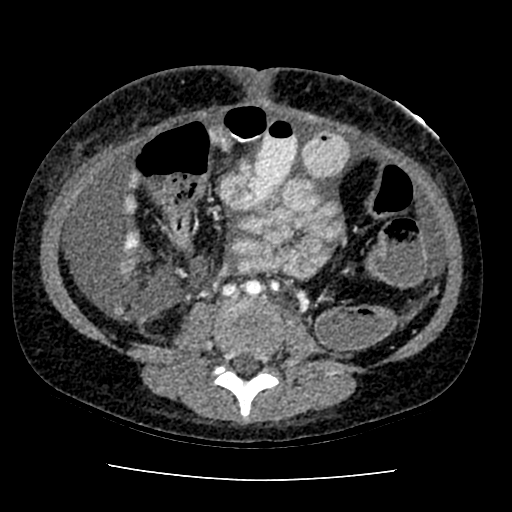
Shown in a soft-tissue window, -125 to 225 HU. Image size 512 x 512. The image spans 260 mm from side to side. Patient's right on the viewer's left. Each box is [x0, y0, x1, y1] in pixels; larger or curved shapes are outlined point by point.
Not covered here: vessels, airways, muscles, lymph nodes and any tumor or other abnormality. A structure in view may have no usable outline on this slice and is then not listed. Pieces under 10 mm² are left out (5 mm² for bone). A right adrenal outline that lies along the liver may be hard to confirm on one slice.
Pediatric CT, axial slice, boy aged 4, IV contrast given.
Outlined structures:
[{"structure": "small bowel", "location": ["outline 131,169 134,171 139,182 137,186 135,207 137,230 141,239 151,250 153,258 149,263 120,275 118,273 118,261 122,248 124,231 124,198 128,176", "outline 244,104 262,105 272,120 286,118 291,121 300,147 316,131 324,128 342,134 351,147 349,161 339,180 348,240 306,283 294,276 263,272 219,280 214,278 223,254 226,218 224,206 212,183 215,176 236,160 243,150 239,143 228,154 220,149 214,140 211,122 224,108"]},
{"structure": "large bowel", "location": ["outline 193,118 201,118 208,124 213,152 207,185 190,221 188,243 181,248 172,239 164,212 142,183 135,168 135,157 139,146 149,136", "outline 428,290 433,290 434,295 411,322 374,345 358,350 338,351 323,346 316,336 314,320 325,310 342,305 371,304 388,307 399,313 414,297", "outline 384,160 402,165 414,185 413,203 408,214 419,224 428,269 422,282 408,288 377,283 364,266 370,245 387,219 367,215 361,201 370,191 378,164"]},
{"structure": "bone", "location": ["outline 219,367 222,367 225,372 230,371 233,373 244,384 261,373 267,373 273,376 277,379 278,382 274,386 260,390 251,400 249,412 246,415 243,415 241,412 240,402 236,395 226,387 215,383 215,380 219,375 215,371"]},
{"structure": "body surface (skin)", "location": ["outline 197,65 303,68 344,76 403,105 422,124 426,124 423,127 433,138 441,141 459,168 473,200 481,244 483,284 479,325 470,355 456,379 439,396 410,411 330,435 271,443 227,443 172,435 124,421 60,393 30,365 14,325 12,260 20,209 36,170 68,127 114,90 155,72"]}]